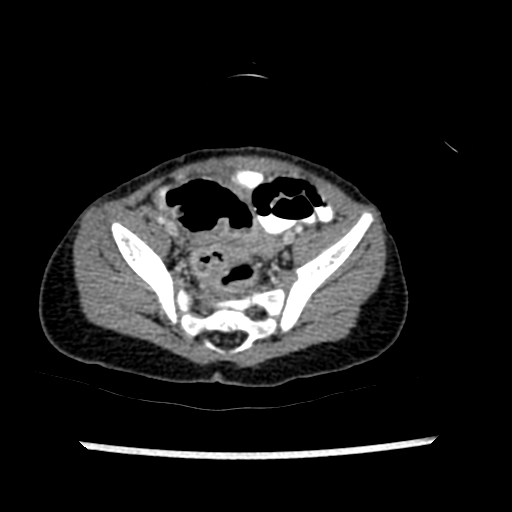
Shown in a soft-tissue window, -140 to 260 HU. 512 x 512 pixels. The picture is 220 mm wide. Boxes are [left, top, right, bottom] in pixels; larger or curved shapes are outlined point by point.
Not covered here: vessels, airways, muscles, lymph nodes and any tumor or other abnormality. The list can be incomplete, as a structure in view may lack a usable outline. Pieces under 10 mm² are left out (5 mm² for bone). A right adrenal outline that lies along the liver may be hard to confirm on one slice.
CT, axial slice, girl, younger than 2 years, IV and oral contrast given.
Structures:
Small bowel: outline 236,170 281,171 302,176 327,195 333,211 332,219 323,223 302,224 280,234 266,233 257,221 248,198 232,179
Large bowel: outline 192,176 227,180 240,191 250,207 261,230 259,247 247,255 257,271 257,279 253,283 233,291 202,291 193,278 189,265 192,249 187,237 152,205 152,193 159,186
Bone: outline 114,223 118,223 134,234 156,254 163,263 172,279 171,298 173,300 175,322 172,321 166,313 157,293 137,274 122,255 113,235 112,225; [178, 292, 187, 311]; outline 278,289 283,291 284,297 283,305 276,315 271,315 262,305 251,301 246,307 240,310 253,322 264,322 269,318 275,321 273,331 256,338 245,349 236,351 249,336 249,333 245,330 233,329 230,326 226,330 202,327 192,335 188,333 186,327 181,322 183,318 188,316 202,319 223,309 236,311 234,307 220,304 245,299 250,300 256,294; outline 364,213 370,214 372,220 359,241 349,255 312,292 294,323 284,330 280,324 282,314 290,290 298,279 297,269 337,243 358,222
Body surface (skin): outline 228,146 261,146 308,160 338,174 373,203 395,243 407,286 407,311 395,340 376,357 348,369 273,387 160,381 84,363 59,351 42,327 38,298 48,261 72,223 109,190 167,160 196,150